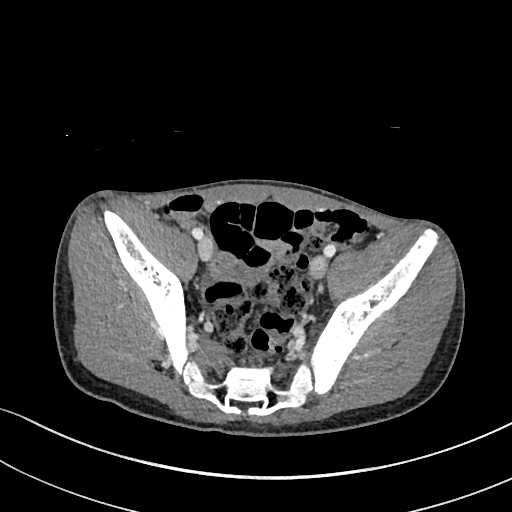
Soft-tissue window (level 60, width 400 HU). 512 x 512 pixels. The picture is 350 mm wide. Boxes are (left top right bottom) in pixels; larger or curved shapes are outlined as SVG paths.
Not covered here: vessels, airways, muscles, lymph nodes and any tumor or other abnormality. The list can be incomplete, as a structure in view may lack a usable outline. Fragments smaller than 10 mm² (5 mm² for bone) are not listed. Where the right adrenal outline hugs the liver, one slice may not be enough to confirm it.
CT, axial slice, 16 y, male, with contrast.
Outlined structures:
Small intestine: outline M187 193L199 194L211 202L275 200L287 206L293 211L292 228L304 235L297 256L291 262L275 263L249 286L229 278L213 279L208 264L215 245L210 236L198 226L181 227L162 215L166 203Z
Urinary bladder: (199 269 211 287)
Large intestine: outline M298 208H350L369 221L371 232L360 242L340 251L333 243H326L312 257L308 273L313 281V291L279 356L269 357L252 351L231 355L204 305L202 293L218 280L235 281L248 288L259 282L274 266L292 264L306 239L305 233L293 226L294 211Z
Bones: outline M106 211L117 215L181 284L187 351L181 368L183 371L188 363H193L203 383L214 385L224 382L233 368L268 369L269 382L276 389L288 392L303 365L310 372L311 382V389L304 394L303 402L257 415L248 410L261 408L263 400L230 398L229 405L240 412L227 413L208 399L194 395L184 381L183 373L173 364L164 334L144 292L120 259L104 219Z with a hole M223 385L228 393L221 405L214 390Z with a hole M270 389L276 394V400L267 409L265 394Z; outline M427 229L437 235L436 243L409 287L391 307L369 324L329 389L318 393L314 389L316 379L312 355L332 314L342 302L363 293L386 276Z
Skin surface: outline M244 179L311 186L390 216L430 222L446 234L461 268L465 309L455 359L445 380L432 396L395 419L365 429L316 437L256 439L192 431L151 421L92 397L71 381L56 344L52 292L58 247L76 207L91 194L104 190L186 192L205 184Z